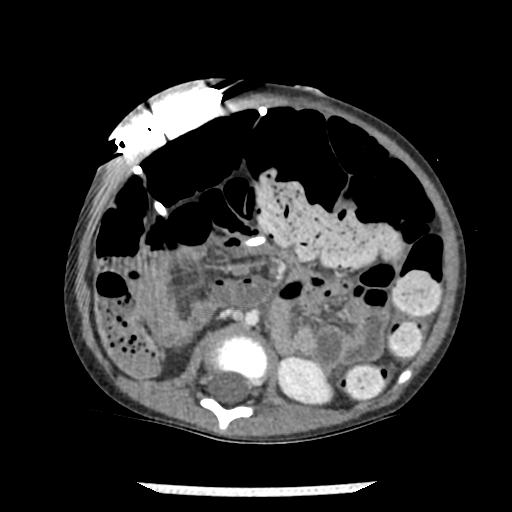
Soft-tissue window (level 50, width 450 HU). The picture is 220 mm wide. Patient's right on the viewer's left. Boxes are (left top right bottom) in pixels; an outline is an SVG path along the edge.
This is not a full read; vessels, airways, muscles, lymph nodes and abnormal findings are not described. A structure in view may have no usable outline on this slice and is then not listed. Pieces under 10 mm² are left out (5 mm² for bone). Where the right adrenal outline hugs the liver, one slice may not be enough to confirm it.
Transverse CT slice, 4-year-old girl, IV contrast given.
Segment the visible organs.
- Vertebral canal: (208 371 250 403)
- Small bowel: outline M223 114L230 115L241 131V164L253 188L255 225L275 247L289 252L297 264L318 268L337 277H346L383 262L395 268V277L389 287L390 314L385 325L381 355L351 363L338 373L333 385L317 360L277 354L264 328L258 306L220 307L205 329L172 354L158 348L136 305L127 273L140 254L150 220L149 185L139 162L166 142Z; outline M331 113L340 114L362 126L416 173L435 206L439 229H429L411 243L403 239L400 210L385 186L373 176L348 173L338 159L328 134L327 117Z; area 73.9 cm²
- Large bowel: outline M134 173L142 174L147 183L148 218L137 257L125 278L161 363L159 374L150 379L130 377L111 361L99 339L93 313L92 254L98 220L116 186Z; outline M272 105L313 107L324 114L329 143L339 164L349 175L374 178L384 187L399 213L403 241L412 244L431 230L438 231L443 238L441 297L425 340L418 353L395 375L387 388L365 401L357 402L343 395L336 381L350 366L377 360L383 355L391 319V288L397 269L389 261L350 272L316 262L298 261L289 250L275 245L261 231L255 217L254 185L243 163V133L232 113L255 108L265 115Z; area 63.5 cm²
- Left kidney: (277 356 333 404); area 3.8 cm²
- Bone: outline M204 398L212 399L224 409L228 410L240 406L249 407L251 408L252 413L247 417H237L233 419L224 429H221L216 415L211 410L205 408L200 403L201 400Z; (216 336 266 383); (399 370 410 382)
- Body surface (skin): outline M191 81H208L234 92L262 85L296 86L317 91L392 129L416 151L437 180L461 233L465 259L463 300L454 333L437 366L418 391L394 413L363 427L306 441H221L163 425L130 411L105 393L84 367L66 322L64 284L70 245L88 191L112 155L117 130L125 117L159 92Z